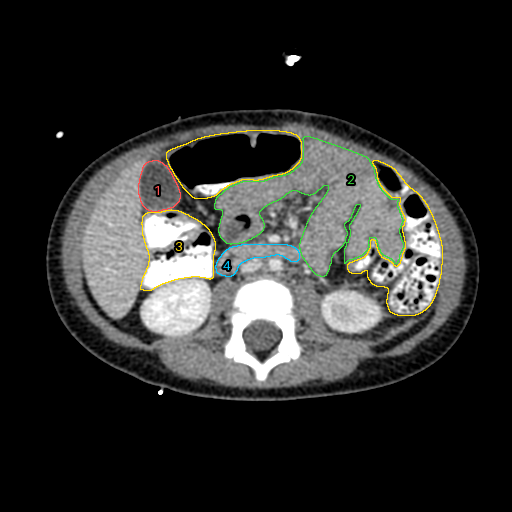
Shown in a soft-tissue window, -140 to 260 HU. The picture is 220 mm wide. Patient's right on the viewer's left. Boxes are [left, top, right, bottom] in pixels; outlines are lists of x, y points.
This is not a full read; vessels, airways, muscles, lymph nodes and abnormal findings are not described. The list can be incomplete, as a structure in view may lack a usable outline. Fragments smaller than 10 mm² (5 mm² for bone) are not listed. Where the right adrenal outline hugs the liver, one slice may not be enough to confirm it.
Transverse CT slice, male, 2 years old, IV contrast given.
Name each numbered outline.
1: gallbladder
2: small intestine
3: large intestine
4: duodenum
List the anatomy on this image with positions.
[{"structure": "liver", "location": ["outline 146,156 137,177 136,194 140,235 147,259 133,304 124,316 114,319 100,307 88,286 82,266 83,235 100,193 119,172"]},
{"structure": "gallbladder", "location": ["[138, 160, 180, 211]"]},
{"structure": "large intestine", "location": ["outline 171,209 197,219 211,232 215,241 213,277 185,277 163,283 151,290 140,289 149,260 142,235 142,216 147,212", "outline 246,130 279,130 296,134 301,141 299,162 282,174 258,180 242,179 214,196 192,197 174,175 166,152 204,136", "outline 373,160 394,168 422,197 441,240 441,274 435,296 425,310 415,315 390,312 386,303 388,289 372,284 366,270 351,273 347,269 349,262 367,253 371,239 375,240 381,256 396,266 405,247 402,232 405,219 399,205 400,198 391,197 382,188"]},
{"structure": "right kidney", "location": ["outline 187,279 202,279 210,288 210,307 202,324 195,330 180,336 166,336 148,329 140,317 140,307 144,300 161,286"]},
{"structure": "small intestine", "location": ["outline 304,136 340,146 369,159 381,189 390,198 398,199 397,206 403,220 399,229 403,248 397,263 383,255 376,239 370,237 368,248 362,255 344,263 345,242 333,254 326,275 320,276 311,270 301,255 299,243 311,213 328,189 327,185 310,195 292,190 265,206 259,212 263,230 251,239 230,244 220,237 218,227 222,211 214,208 216,197 239,182 263,181 292,171 302,161"]},
{"structure": "duodenum", "location": ["outline 241,244 291,245 298,250 299,259 297,261 290,261 278,254 265,257 254,257 242,262 238,266 235,273 231,276 225,276 217,273 215,265 221,254 229,247"]},
{"structure": "left kidney", "location": ["[320, 289, 383, 333]"]},
{"structure": "bones", "location": ["outline 260,279 273,280 289,291 292,301 290,311 294,319 294,337 300,348 299,355 295,359 291,358 287,362 275,365 263,380 256,377 256,372 251,366 236,362 225,355 225,347 232,335 232,315 239,310 234,305 236,295 242,286 with a hole 257,318 274,321 283,333 278,352 263,364 245,351 241,335 242,330"]},
{"structure": "skin surface", "location": ["outline 249,109 307,111 361,126 416,158 459,203 477,245 478,287 471,314 461,334 434,363 400,381 348,394 281,401 214,399 171,391 128,375 93,355 66,328 50,294 46,252 56,210 78,175 114,146 162,124 200,114"]}]